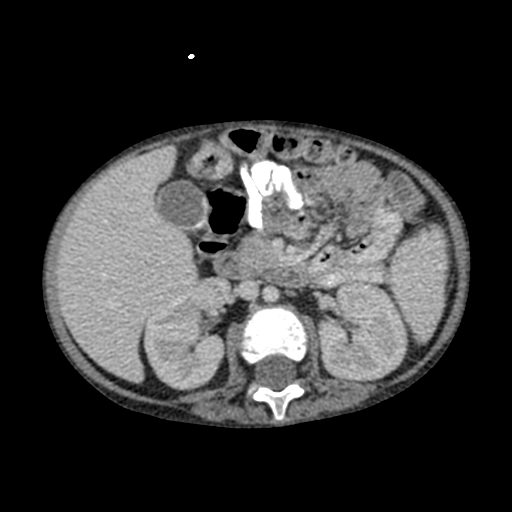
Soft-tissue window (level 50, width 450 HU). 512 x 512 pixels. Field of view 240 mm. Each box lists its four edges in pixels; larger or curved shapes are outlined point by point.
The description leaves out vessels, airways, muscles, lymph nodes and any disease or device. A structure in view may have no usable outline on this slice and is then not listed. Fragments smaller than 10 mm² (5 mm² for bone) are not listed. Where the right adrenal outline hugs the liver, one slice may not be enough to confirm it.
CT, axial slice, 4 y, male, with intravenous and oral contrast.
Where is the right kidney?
Outline (213, 277) (227, 281) (229, 294) (215, 310) (200, 310) (201, 317) (197, 321) (199, 335) (187, 349) (192, 352) (206, 338) (215, 334) (223, 344) (223, 352) (209, 379) (192, 389) (178, 389) (160, 378) (147, 357) (144, 346) (146, 322) (159, 305) (195, 283); 13.7 cm².
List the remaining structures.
Spinal canal: left=256, top=356, right=295, bottom=388
Liver: outline (171, 144) (176, 146) (173, 169) (169, 177) (158, 185) (152, 210) (162, 223) (189, 238) (198, 278) (159, 303) (146, 318) (137, 348) (143, 367) (143, 379) (139, 383) (118, 377) (103, 368) (72, 335) (59, 303) (58, 251) (76, 208) (98, 180) (132, 158); 44.0 cm²
Gallbladder: left=153, top=180, right=208, bottom=232; 4.9 cm²
Spleen: outline (429, 222) (436, 222) (445, 232) (449, 245) (449, 270) (443, 292) (442, 313) (428, 341) (420, 345) (394, 295) (388, 273) (400, 242); 11.5 cm²
Pancreas: left=238, top=233, right=276, bottom=270; 2.5 cm²
Duodenum: outline (232, 250) (236, 253) (238, 260) (243, 265) (257, 271) (292, 267) (303, 262) (308, 262) (306, 271) (308, 283) (303, 287) (287, 288) (258, 277) (236, 280) (220, 276) (214, 270) (212, 261); 3.9 cm²
Small intestine: outline (242, 160) (257, 164) (273, 160) (292, 167) (335, 166) (342, 170) (351, 169) (359, 161) (371, 164) (382, 177) (387, 204) (403, 219) (403, 227) (384, 260) (386, 280) (342, 281) (328, 288) (311, 283) (308, 278) (310, 263) (332, 240) (341, 223) (338, 220) (321, 221) (313, 234) (304, 240) (296, 240) (283, 233) (270, 237) (251, 227) (248, 223) (249, 194) (239, 168); 29.5 cm²
Large intestine: outline (239, 126) (299, 136) (322, 136) (335, 146) (343, 144) (356, 150) (359, 156) (351, 166) (343, 167) (333, 159) (315, 164) (308, 163) (302, 156) (288, 160) (268, 151) (262, 159) (254, 160) (232, 151) (233, 171) (222, 182) (245, 192) (245, 222) (227, 250) (214, 258) (199, 257) (196, 246) (208, 228) (210, 207) (201, 182) (188, 175) (185, 164) (203, 138) (214, 140) (225, 130); left=383, top=169, right=425, bottom=224; 20.4 cm²
Left kidney: outline (346, 283) (366, 283) (382, 288) (407, 332) (405, 352) (398, 366) (378, 379) (340, 378) (330, 373) (324, 365) (318, 323) (321, 320) (339, 323) (346, 331) (349, 342) (352, 332) (359, 327) (349, 320) (338, 303) (337, 290); 14.0 cm²
Bones: outline (272, 308) (281, 308) (291, 312) (301, 324) (305, 335) (303, 356) (296, 360) (283, 353) (276, 352) (269, 353) (256, 361) (250, 362) (242, 353) (248, 351) (244, 346) (244, 341) (249, 338) (244, 335) (245, 328) (255, 313); outline (292, 384) (297, 384) (303, 390) (303, 392) (301, 395) (293, 397) (287, 402) (281, 419) (276, 418) (274, 411) (268, 402) (264, 400) (257, 400) (253, 397) (253, 395) (260, 387) (268, 388) (273, 392) (280, 392)
Skin surface: outline (262, 121) (315, 124) (368, 138) (411, 159) (444, 187) (461, 213) (470, 250) (468, 295) (457, 330) (435, 364) (414, 383) (379, 403) (343, 415) (279, 427) (227, 428) (162, 419) (123, 407) (98, 391) (73, 367) (50, 328) (42, 294) (42, 264) (52, 225) (64, 204) (88, 176) (116, 154) (146, 138) (193, 125) (245, 125)